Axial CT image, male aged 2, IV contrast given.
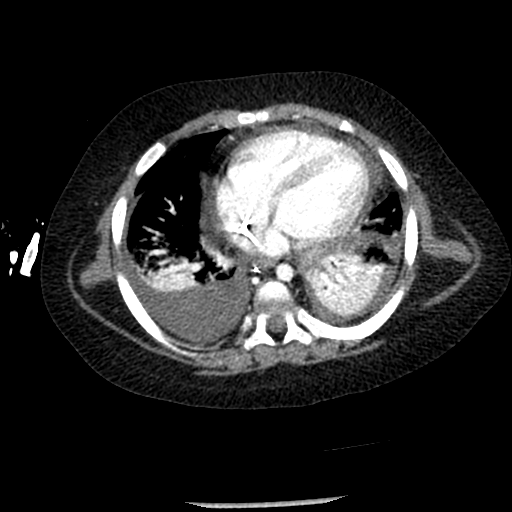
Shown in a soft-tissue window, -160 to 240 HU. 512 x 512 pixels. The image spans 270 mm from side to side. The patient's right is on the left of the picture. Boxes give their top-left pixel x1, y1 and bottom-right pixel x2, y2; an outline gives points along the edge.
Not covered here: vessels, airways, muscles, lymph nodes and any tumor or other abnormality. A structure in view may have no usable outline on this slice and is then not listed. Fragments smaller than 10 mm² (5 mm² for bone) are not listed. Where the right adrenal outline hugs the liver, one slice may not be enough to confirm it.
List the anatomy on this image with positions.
- Right lung: outline [204, 128, 226, 128, 232, 145, 224, 169, 209, 186, 201, 218, 201, 240, 214, 269, 203, 274, 197, 262, 164, 250, 156, 250, 151, 257, 142, 260, 134, 259, 125, 248, 124, 238, 136, 183, 172, 142]
- Heart: outline [284, 128, 324, 132, 353, 144, 365, 158, 371, 172, 370, 193, 358, 222, 332, 245, 294, 257, 257, 257, 234, 247, 226, 239, 214, 208, 214, 184, 225, 159, 241, 143, 257, 134]
- Esophagus: x1=249 y1=260 x2=272 y2=272
- Spinal canal: x1=266 y1=313 x2=287 y2=333
- Left lung: x1=371 y1=190 x2=402 y2=231
- Bones: x1=112 y1=198 x2=126 y2=244; outline [118, 276, 123, 277, 127, 281, 138, 301, 167, 343, 155, 338, 136, 319, 122, 295, 119, 286]; outline [158, 143, 164, 147, 164, 150, 151, 165, 143, 172, 138, 174, 136, 172, 136, 167, 139, 161, 151, 148]; x1=238 y1=112 x2=268 y2=123; x1=242 y1=316 x2=252 y2=330; outline [261, 314, 266, 315, 265, 332, 274, 343, 272, 345, 267, 343, 257, 343, 246, 348, 244, 345, 246, 341, 256, 331, 257, 319]; x1=259 y1=282 x2=287 y2=298; outline [286, 313, 291, 314, 294, 323, 311, 337, 311, 340, 308, 343, 302, 342, 297, 339, 291, 339, 287, 342, 284, 342, 284, 338, 288, 331, 287, 322, 285, 318]; outline [399, 290, 402, 291, 402, 294, 394, 310, 379, 327, 362, 338, 335, 339, 321, 335, 316, 336, 298, 319, 298, 313, 303, 310, 310, 317, 323, 324, 324, 323, 339, 328, 357, 326, 375, 315]; x1=340 y1=121 x2=351 y2=130; outline [380, 149, 387, 152, 399, 164, 406, 178, 407, 184, 405, 188, 403, 188, 396, 181, 388, 169, 380, 155]; x1=405 y1=209 x2=417 y2=264
- Skin surface: outline [290, 71, 333, 71, 356, 76, 384, 89, 408, 108, 476, 189, 510, 242, 510, 286, 447, 352, 393, 381, 350, 395, 297, 407, 217, 409, 146, 397, 113, 384, 98, 374, 58, 329, 46, 308, 39, 285, 38, 271, 43, 262, 46, 224, 70, 176, 104, 126, 124, 107, 149, 92, 181, 82]